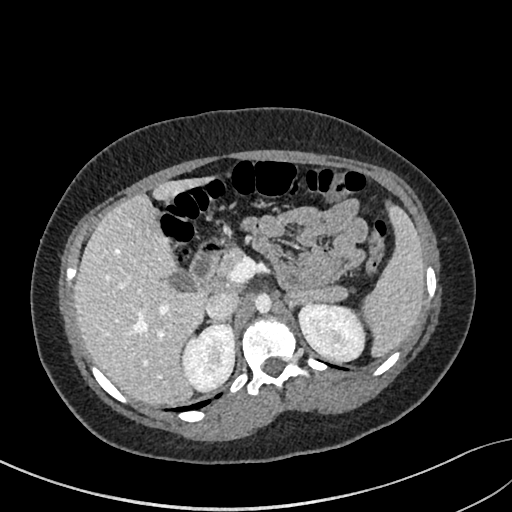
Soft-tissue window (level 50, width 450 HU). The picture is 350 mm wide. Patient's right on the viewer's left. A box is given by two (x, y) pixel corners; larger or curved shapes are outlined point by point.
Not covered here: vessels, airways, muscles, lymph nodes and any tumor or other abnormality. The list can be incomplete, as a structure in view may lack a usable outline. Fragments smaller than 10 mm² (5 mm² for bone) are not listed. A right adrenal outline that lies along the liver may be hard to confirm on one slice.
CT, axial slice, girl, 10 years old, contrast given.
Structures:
- Liver: outline (139, 195) (148, 199) (173, 261) (173, 269) (157, 280) (177, 296) (207, 291) (203, 321) (188, 335) (179, 353) (181, 374) (191, 394) (186, 400) (176, 403) (143, 403) (112, 383) (90, 357) (75, 310) (77, 275) (92, 234) (112, 210); outline (207, 177) (209, 179) (191, 187) (182, 189) (164, 199) (159, 199) (152, 194) (154, 187) (161, 182) (189, 180); about 85.6 cm² on this slice
- Large intestine: outline (215, 178) (221, 178) (224, 181) (226, 192) (222, 197) (214, 199) (209, 208) (199, 215) (195, 222) (196, 231) (191, 242) (189, 259) (179, 264) (159, 224) (162, 207) (177, 194) (201, 186); outline (241, 160) (283, 160) (295, 163) (299, 169) (300, 186) (298, 192) (292, 196) (275, 197) (261, 194) (240, 195) (232, 188) (230, 171) (232, 166); outline (318, 166) (329, 166) (345, 170) (360, 171) (367, 177) (368, 185) (362, 192) (355, 193) (339, 201) (329, 203) (320, 195) (309, 191) (305, 186) (305, 170) (310, 167); outline (378, 217) (381, 217) (386, 221) (389, 228) (389, 232) (386, 241) (385, 255) (378, 266) (374, 279) (370, 280) (366, 275) (365, 271) (366, 260) (369, 252) (367, 242) (371, 231) (372, 223); about 37.1 cm² on this slice
- Gallbladder: outline (178, 270) (186, 271) (192, 276) (198, 287) (198, 289) (195, 292) (177, 293) (168, 284) (161, 281) (160, 278) (173, 271); about 2.9 cm² on this slice
- Right kidney: outline (220, 323) (228, 324) (233, 329) (234, 367) (220, 386) (208, 392) (199, 392) (187, 382) (184, 376) (182, 365) (184, 347) (192, 335) (197, 336) (204, 329); about 13.6 cm² on this slice
- Duodenum: outline (210, 240) (223, 242) (226, 244) (227, 247) (218, 255) (215, 271) (211, 278) (206, 283) (200, 284) (190, 270) (190, 266) (199, 247) (204, 242); about 4.6 cm² on this slice
- Pancreas: outline (235, 247) (241, 250) (242, 255) (231, 265) (224, 275) (220, 275) (217, 269) (220, 257) (229, 249); outline (336, 286) (343, 286) (347, 290) (347, 296) (344, 299) (337, 302) (312, 301) (301, 304) (294, 304) (291, 302) (286, 294) (325, 290); about 5.4 cm² on this slice
- Small intestine: outline (353, 198) (359, 200) (358, 215) (368, 227) (365, 255) (356, 268) (327, 287) (297, 291) (281, 287) (270, 261) (252, 247) (252, 234) (240, 228) (245, 216) (277, 215) (297, 207) (328, 209); about 37.6 cm² on this slice
- Spinal canal: outline (271, 357) (277, 357) (285, 362) (284, 367) (277, 377) (266, 373) (262, 368) (264, 362)
- Left kidney: outline (310, 304) (342, 306) (350, 309) (358, 316) (364, 331) (365, 342) (362, 351) (355, 359) (345, 362) (328, 359) (308, 343) (300, 327) (298, 313) (303, 307); about 14.2 cm² on this slice
- Spleen: outline (388, 199) (407, 215) (415, 227) (422, 252) (425, 285) (421, 309) (411, 331) (391, 351) (375, 357) (372, 355) (372, 329) (359, 307) (375, 289) (394, 254) (396, 237) (386, 206); about 25.8 cm² on this slice
- Skeleton: (67, 268)-(75, 279); outline (93, 368) (96, 368) (115, 387) (125, 398) (125, 401) (121, 401) (111, 395) (98, 383) (93, 373); outline (189, 411) (198, 411) (204, 415) (201, 419) (191, 422) (186, 421) (179, 416) (181, 413); (230, 374)-(247, 392); outline (260, 320) (274, 320) (283, 324) (295, 340) (292, 356) (289, 359) (270, 355) (262, 362) (260, 369) (267, 375) (277, 378) (285, 367) (291, 363) (306, 374) (291, 375) (280, 386) (274, 383) (262, 383) (254, 395) (248, 392) (247, 387) (253, 379) (253, 372) (244, 355) (242, 341) (247, 329); (308, 358)-(326, 370); outline (396, 352) (398, 353) (398, 358) (396, 361) (385, 371) (376, 375) (374, 374) (375, 371) (390, 356); outline (428, 268) (431, 268) (433, 270) (435, 276) (435, 289) (431, 296) (427, 288) (426, 274)
- Outer skin contour: outline (264, 107) (310, 110) (353, 124) (397, 152) (437, 187) (459, 221) (473, 262) (475, 299) (464, 341) (447, 371) (418, 405) (396, 421) (336, 449) (263, 463) (202, 464) (152, 459) (114, 447) (93, 434) (73, 414) (52, 384) (38, 354) (30, 308) (30, 286) (44, 230) (80, 170) (100, 151) (126, 134) (182, 116)